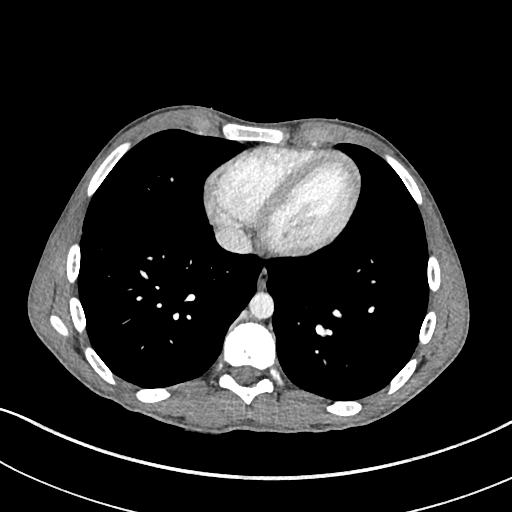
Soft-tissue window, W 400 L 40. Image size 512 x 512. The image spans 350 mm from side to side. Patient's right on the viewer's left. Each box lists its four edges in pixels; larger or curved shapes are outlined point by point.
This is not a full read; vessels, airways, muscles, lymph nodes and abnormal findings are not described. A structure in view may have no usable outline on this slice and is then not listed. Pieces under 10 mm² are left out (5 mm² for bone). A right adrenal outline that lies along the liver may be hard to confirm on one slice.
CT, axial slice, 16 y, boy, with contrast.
Anatomy:
Spinal canal: outline (241, 365) (251, 365) (256, 370) (257, 380) (254, 384) (243, 385) (235, 380) (235, 370) (238, 366)
Right lung: outline (164, 130) (182, 130) (197, 136) (230, 140) (242, 146) (240, 151) (222, 161) (205, 177) (201, 186) (201, 202) (217, 244) (232, 254) (252, 254) (260, 271) (253, 294) (223, 336) (219, 354) (200, 375) (164, 387) (143, 387) (117, 375) (92, 345) (78, 289) (80, 241) (92, 197) (112, 169) (137, 144) with a hole (140, 269) (149, 276) (148, 280) (139, 274) with a hole (189, 293) (196, 298) (185, 302) (183, 299) with a hole (175, 311) (180, 313) (177, 320) (171, 318)
Left lung: outline (341, 144) (362, 146) (391, 167) (419, 210) (427, 244) (427, 307) (413, 352) (386, 385) (357, 399) (324, 397) (296, 385) (284, 372) (276, 352) (276, 334) (272, 325) (274, 299) (266, 286) (268, 271) (259, 265) (261, 260) (272, 258) (309, 256) (331, 244) (346, 227) (358, 204) (362, 176) (355, 161) (339, 147) with a hole (333, 309) (338, 309) (342, 316) (336, 318) (331, 313) with a hole (317, 323) (331, 329) (332, 334) (325, 338) (319, 336) (315, 332)
Heart: outline (266, 143) (334, 148) (347, 155) (359, 172) (357, 201) (344, 227) (330, 242) (305, 255) (264, 258) (251, 252) (229, 251) (216, 240) (208, 219) (203, 188) (209, 175) (239, 153)
Esophagus: left=257, top=267, right=267, bottom=291
Bones: left=50, top=316, right=67, bottom=335; outline (74, 245) (76, 245) (79, 249) (79, 267) (76, 277) (73, 281) (70, 281) (67, 276) (66, 264) (70, 248); outline (72, 298) (75, 298) (79, 302) (83, 311) (85, 324) (81, 331) (79, 331) (76, 328) (72, 320) (70, 312) (70, 300); outline (88, 348) (90, 348) (98, 356) (110, 371) (114, 381) (113, 383) (106, 381) (92, 367) (85, 354); outline (123, 144) (128, 145) (126, 150) (116, 161) (95, 190) (91, 194) (88, 194) (88, 186) (98, 168) (114, 150); outline (158, 388) (164, 389) (169, 395) (166, 398) (155, 402) (144, 402) (140, 400) (136, 395) (139, 391) (144, 389); outline (226, 374) (230, 376) (238, 385) (243, 387) (253, 387) (260, 381) (266, 379) (271, 383) (273, 388) (270, 392) (266, 391) (257, 394) (248, 404) (236, 393) (220, 385) (220, 378); outline (228, 124) (234, 124) (251, 128) (278, 130) (281, 132) (282, 137) (277, 142) (257, 139) (231, 139) (224, 132) (224, 127); outline (249, 322) (256, 323) (265, 328) (274, 342) (273, 362) (262, 369) (252, 365) (232, 365) (224, 358) (224, 346) (227, 336) (240, 324); left=271, top=370, right=279, bottom=379; outline (336, 402) (356, 402) (360, 405) (360, 409) (356, 413) (347, 416) (338, 415) (328, 411) (328, 406); outline (387, 157) (392, 158) (401, 165) (413, 179) (421, 195) (420, 203) (417, 202) (413, 197) (402, 178) (389, 163); outline (411, 360) (415, 360) (416, 362) (414, 370) (411, 375) (400, 387) (392, 393) (389, 393) (392, 380); outline (430, 312) (433, 312) (435, 315) (435, 326) (429, 340) (426, 343) (423, 343) (420, 339) (420, 329) (424, 319); outline (432, 257) (437, 261) (440, 270) (440, 283) (435, 290) (433, 290) (430, 287) (428, 282) (428, 262)
Skin surface: outline (171, 106) (202, 106) (250, 122) (331, 118) (367, 128) (389, 142) (427, 187) (461, 266) (469, 322) (463, 345) (454, 359) (421, 391) (387, 415) (357, 427) (319, 433) (237, 430) (214, 435) (181, 429) (130, 411) (98, 395) (76, 378) (43, 343) (31, 324) (28, 296) (32, 279) (54, 226) (102, 149) (134, 120)